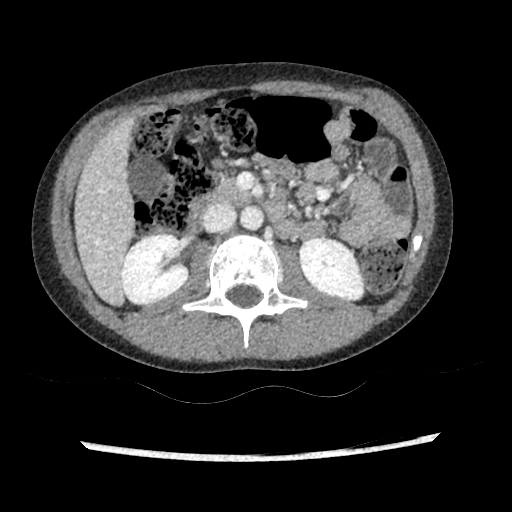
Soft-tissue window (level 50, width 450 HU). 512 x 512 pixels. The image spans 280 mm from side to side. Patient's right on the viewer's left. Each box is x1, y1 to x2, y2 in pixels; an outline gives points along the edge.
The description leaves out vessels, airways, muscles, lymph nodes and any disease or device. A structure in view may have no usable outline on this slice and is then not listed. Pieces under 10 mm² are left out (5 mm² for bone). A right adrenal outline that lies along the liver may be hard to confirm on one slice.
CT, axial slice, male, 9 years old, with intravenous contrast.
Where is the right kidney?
Outline [155, 234, 171, 235, 179, 241, 180, 245, 179, 252, 165, 262, 163, 269, 166, 271, 175, 264, 181, 264, 186, 267, 188, 276, 180, 287, 168, 295, 151, 303, 136, 304, 128, 299, 124, 291, 122, 283, 124, 259, 128, 250, 135, 243].
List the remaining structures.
Liver: outline [128, 118, 133, 120, 126, 162, 132, 223, 129, 243, 120, 265, 124, 301, 117, 307, 104, 301, 88, 281, 76, 243, 73, 206, 78, 179, 93, 147, 110, 128]
Gallbladder: x1=128 y1=158 x2=165 y2=196
Large intestine: outline [254, 94, 301, 95, 327, 101, 333, 115, 323, 127, 323, 133, 331, 146, 331, 154, 316, 161, 298, 163, 256, 150, 234, 150, 208, 138, 203, 142, 202, 151, 207, 165, 221, 181, 213, 190, 193, 201, 189, 234, 182, 238, 161, 231, 133, 241, 134, 200, 157, 196, 168, 180, 168, 168, 162, 158, 130, 155, 136, 118, 145, 112, 201, 107]; x1=359 y1=236 x2=409 y2=295
Duodenum: outline [211, 192, 216, 192, 226, 199, 241, 198, 246, 192, 257, 197, 281, 199, 285, 203, 285, 211, 279, 221, 271, 222, 263, 209, 255, 202, 250, 202, 241, 207, 236, 207, 227, 201, 215, 202, 204, 211, 202, 216, 203, 230, 201, 233, 196, 234, 192, 230, 191, 226, 191, 217, 194, 204, 199, 198]
Pancreas: x1=217 y1=178 x2=243 y2=197
Spinal canal: x1=228 y1=282 x2=261 y2=308
Small intestine: outline [347, 104, 355, 104, 370, 112, 396, 140, 413, 195, 411, 231, 407, 236, 383, 235, 359, 247, 337, 237, 323, 235, 283, 240, 276, 235, 274, 224, 286, 218, 300, 223, 308, 214, 295, 194, 299, 180, 296, 177, 267, 176, 255, 167, 252, 155, 257, 153, 295, 164, 310, 164, 331, 157, 333, 146, 324, 128, 328, 122, 338, 118, 340, 110]
Left kidney: outline [319, 237, 335, 240, 352, 253, 363, 285, 363, 295, 359, 299, 344, 299, 316, 289, 304, 275, 299, 258, 300, 247, 304, 241]
Skeleton: outline [238, 235, 253, 236, 265, 242, 275, 259, 279, 291, 285, 296, 307, 301, 305, 307, 290, 307, 281, 313, 256, 316, 249, 327, 246, 347, 243, 328, 236, 317, 211, 311, 185, 310, 182, 307, 184, 304, 203, 300, 210, 294, 211, 256, 221, 244] with a hole [242, 282, 254, 284, 262, 291, 263, 298, 257, 305, 244, 309, 225, 297, 224, 293, 229, 287]; x1=413 y1=235 x2=421 y2=250
Outer skin contour: outline [248, 62, 291, 62, 362, 75, 390, 87, 411, 105, 437, 143, 451, 186, 453, 224, 443, 275, 424, 307, 400, 330, 361, 353, 329, 365, 297, 371, 240, 369, 187, 373, 139, 363, 86, 335, 55, 305, 44, 289, 32, 251, 32, 215, 40, 179, 53, 152, 71, 127, 88, 110, 112, 94, 142, 80, 176, 70]